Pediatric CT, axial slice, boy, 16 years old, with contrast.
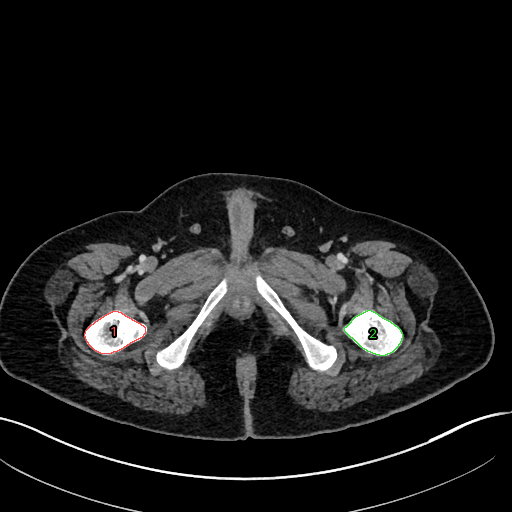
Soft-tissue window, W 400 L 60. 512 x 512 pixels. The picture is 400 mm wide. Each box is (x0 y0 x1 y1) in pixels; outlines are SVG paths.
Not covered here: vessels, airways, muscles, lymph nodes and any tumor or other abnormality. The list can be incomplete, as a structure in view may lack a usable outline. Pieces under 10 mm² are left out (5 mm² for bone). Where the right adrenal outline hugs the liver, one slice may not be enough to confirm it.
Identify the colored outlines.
1: upper right femur
2: upper left femur
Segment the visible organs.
Upper right femur: outline M112 311L121 312L143 325L145 327V333L142 337L117 351L111 353H100L88 344L84 333L91 324Z; area 10.9 cm². The upper left femur is at outline M367 310L377 313L400 329L402 333L401 341L392 352L385 355H379L367 351L344 331V327L355 316Z; area 10.8 cm². The remaining bones are at outline M224 280L226 288L225 293L195 331L185 351L182 362L177 367L171 369L160 365L156 358L157 354L168 347L184 333L198 316L209 295Z; outline M259 276L275 292L285 309L307 334L323 344L332 346L335 349L337 355L336 358L327 369H316L310 365L303 346L293 328L258 291L256 279Z. Body surface (skin) at outline M215 172L292 180L347 208L394 220L436 240L457 259L485 303L493 326V349L487 362L424 403L366 425L300 439L237 441L172 437L107 421L60 401L1 369V294L20 265L41 244L99 216L138 210L182 180Z.